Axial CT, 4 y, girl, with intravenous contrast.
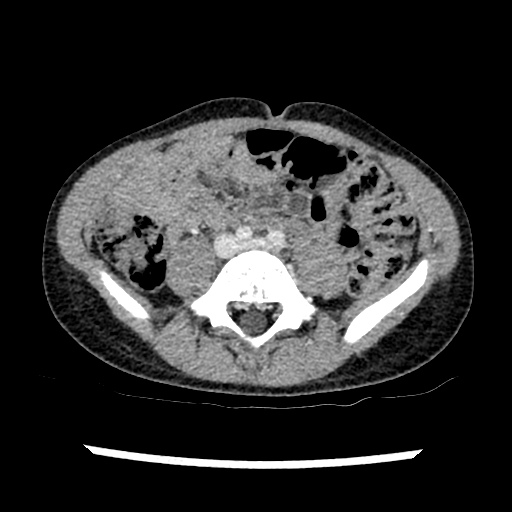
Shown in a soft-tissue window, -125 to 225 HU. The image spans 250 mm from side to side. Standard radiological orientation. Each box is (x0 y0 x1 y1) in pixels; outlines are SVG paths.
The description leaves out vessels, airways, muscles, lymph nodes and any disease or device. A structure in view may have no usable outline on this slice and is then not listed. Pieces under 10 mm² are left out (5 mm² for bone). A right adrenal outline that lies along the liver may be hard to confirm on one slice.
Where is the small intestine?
Outline M256 127L286 128L328 140L342 149L345 169L331 184L362 234L361 251L354 260L350 262L339 250L319 245L296 253L282 231L262 230L247 224L195 233L172 246L162 222L136 204L122 206L98 217L100 202L128 169L148 152L155 149L163 152L170 144L179 141Z; about 51.8 cm² on this slice.
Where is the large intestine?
Outline M130 207L140 208L150 214L163 226L167 236V282L155 293H143L126 281L106 261L96 243L95 232L99 223L108 215Z; outline M348 147L369 154L390 173L405 194L416 221L406 268L390 282L360 298L352 297L347 286L350 267L363 250L364 233L334 186L335 180L346 171L345 150Z; about 28.9 cm² on this slice.
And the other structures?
Skeleton: outline M101 272L106 273L127 294L134 299L144 309L147 316L144 318L137 317L118 303V301L105 286L101 278Z; outline M251 250L265 251L275 256L301 295L314 308L309 318H304L298 327L278 330L258 346L246 338L261 336L275 323L283 311L280 302L230 300L226 304V311L243 336L227 326H213L207 315L198 314L191 306L210 288L232 258Z; outline M423 260H426L427 262V273L424 282L358 339L353 342L346 340L344 336L354 318L364 309L391 293L401 285Z
Outer skin contour: outline M219 98H248L277 109L301 102L337 106L365 120L408 149L450 186L465 211L471 232L473 291L463 323L435 357L401 377L368 387L292 398L244 397L193 391L136 377L100 360L65 331L50 308L42 276L46 221L58 191L78 166L110 143L182 110Z